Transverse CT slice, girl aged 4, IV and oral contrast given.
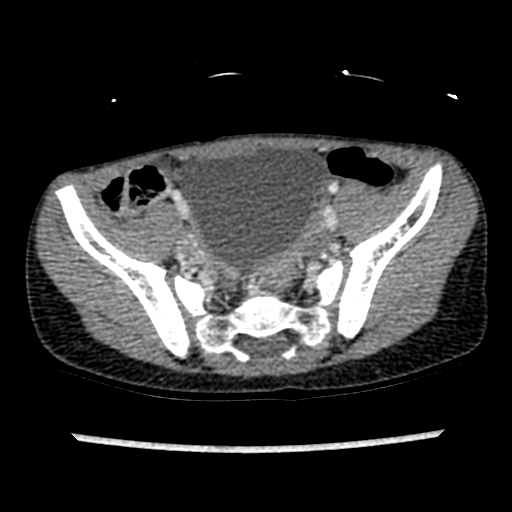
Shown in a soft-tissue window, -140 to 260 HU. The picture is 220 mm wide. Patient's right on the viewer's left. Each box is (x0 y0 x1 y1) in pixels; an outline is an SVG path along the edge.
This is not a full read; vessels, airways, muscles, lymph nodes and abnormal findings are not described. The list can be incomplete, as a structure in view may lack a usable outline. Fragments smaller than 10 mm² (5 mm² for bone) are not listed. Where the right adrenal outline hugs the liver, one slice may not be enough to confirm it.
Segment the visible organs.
Large intestine at outline M139 161L156 162L165 170L169 178V193L136 217L122 221L110 215L100 205L98 187L104 178L111 173Z; outline M291 247L298 248L305 254L303 272L297 283L287 291L282 292L269 291L258 287L254 281L257 270L264 263Z; outline M350 144L369 148L385 157L395 167L396 176L394 180L386 186H375L332 175L326 165L327 154L335 148Z. Urinary bladder: outline M276 148H302L321 158L325 177L319 204L309 226L283 248L247 262L233 260L211 246L200 232L188 200L176 183V173L191 159L230 158L255 150Z. The bones are at outline M69 185L75 190L87 217L109 243L133 259L151 262L165 270L164 280L177 304L189 341L183 356L175 354L164 344L129 286L77 241L56 194L57 190Z; outline M176 276H180L190 282L196 283L203 289L204 296L201 305L205 313L201 315H192L185 307L175 289L174 279Z; outline M258 296H271L301 309H314L318 306L327 313L329 330L321 341L314 345L307 344L302 333L293 327H285L265 336L237 332L230 339V345L248 357L245 361L238 359L229 350L209 352L202 346L196 334V324L201 319L207 315L220 317L225 314L234 315L237 313L236 309L244 302Z; (285 350 293 357); outline M331 260L341 262L343 267L342 277L334 298L330 303L326 305H321L320 302L322 296L317 286L316 280L317 277L324 270L332 265Z; outline M437 164L441 169V179L431 215L386 264L374 288L363 323L353 336H345L338 331L339 303L352 265L350 252L361 242L384 230L400 215L416 194L426 173Z. Skin surface at outline M256 132L316 133L348 142L421 143L441 148L457 158L479 189L488 225V316L484 334L475 348L459 358L424 371L370 385L325 391L239 395L174 393L127 385L80 371L52 356L38 339L32 325L24 273L28 229L47 186L64 172L81 166L136 156L183 142Z.